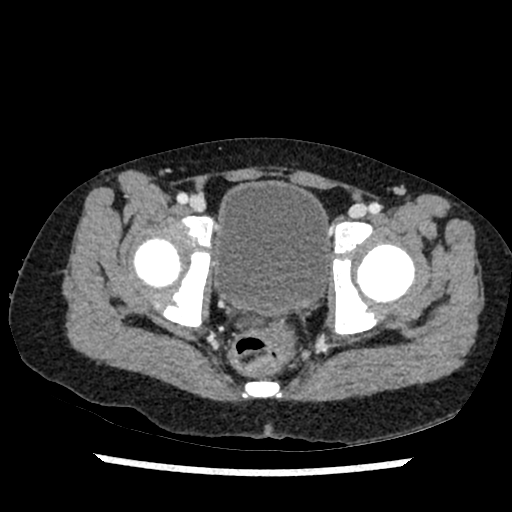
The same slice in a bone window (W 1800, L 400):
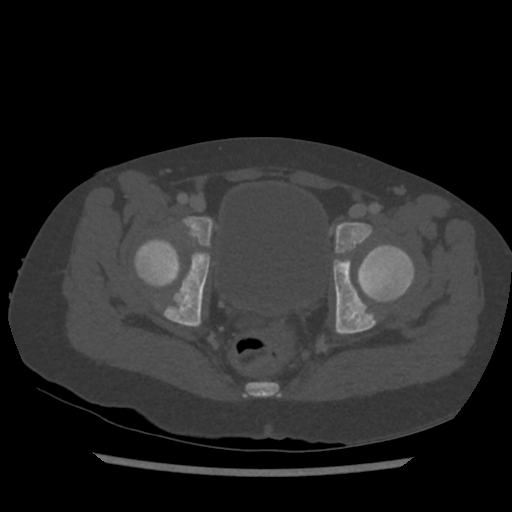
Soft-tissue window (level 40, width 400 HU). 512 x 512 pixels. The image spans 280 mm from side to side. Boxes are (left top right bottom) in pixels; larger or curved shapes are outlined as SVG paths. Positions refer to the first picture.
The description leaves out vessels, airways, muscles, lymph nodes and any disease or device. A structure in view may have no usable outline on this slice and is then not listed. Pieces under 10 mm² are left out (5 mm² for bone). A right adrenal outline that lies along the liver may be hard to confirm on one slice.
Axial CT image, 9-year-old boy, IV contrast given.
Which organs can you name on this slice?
Head of the right femur, bladder, rectum, large bowel and head of the left femur.
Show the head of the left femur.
Outline M382 244H393L402 249L411 260L414 270L413 279L406 291L390 301H378L368 296L360 287L357 277L358 266L364 257L374 247Z.
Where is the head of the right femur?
At (134 238 179 287).
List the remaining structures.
- Bladder: outline M266 180L289 182L313 194L325 210L329 232L328 278L324 293L307 307L276 316H265L230 305L218 296L212 280L218 214L224 196L236 186Z
- Rectum: outline M273 321L284 322L295 333L296 348L289 363L280 371L262 378L250 377L237 371L228 359V350L233 340L250 328H263Z
- Large bowel: (235 314 269 330)
- Remaining bones: outline M195 252L207 253L209 255V266L203 288L201 321L196 326H188L167 318L164 315V311L168 306L176 305L173 296L179 289L182 280L188 272L191 264V257Z; (183 216 212 245); (243 382 280 396); outline M337 259H347L350 262L349 275L351 283L361 300L366 305V311L371 312L375 320V323L368 329L354 333H339L336 331V292L334 286L333 265L334 261Z; (335 222 371 253)
- Body surface (skin): outline M257 137L288 138L335 146L423 178L476 210L510 244V298L497 338L479 379L450 418L421 431L363 445L287 439L197 438L165 431L129 409L88 402L44 378L26 363L10 324V297L24 258L38 232L70 192L102 170L143 156L213 140Z